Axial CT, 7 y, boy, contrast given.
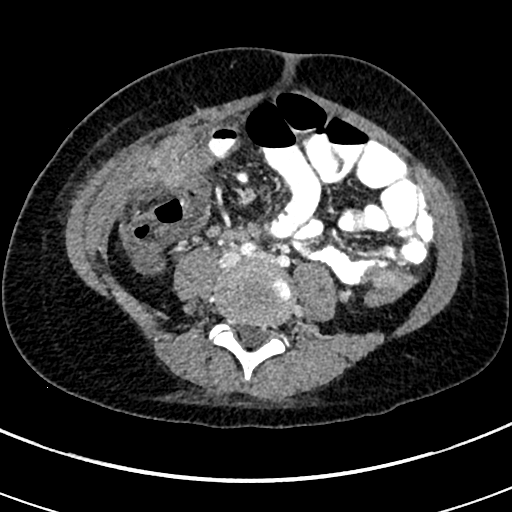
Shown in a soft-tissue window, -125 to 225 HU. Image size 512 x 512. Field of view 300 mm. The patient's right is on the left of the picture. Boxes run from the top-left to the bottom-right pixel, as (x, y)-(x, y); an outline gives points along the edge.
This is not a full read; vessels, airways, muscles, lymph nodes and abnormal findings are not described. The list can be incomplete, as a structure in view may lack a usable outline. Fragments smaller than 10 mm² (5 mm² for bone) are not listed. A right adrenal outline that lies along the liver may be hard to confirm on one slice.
Structures:
| Organ or tissue | Where |
|---|---|
| Small intestine | outline (282, 90) (302, 92) (370, 133) (403, 160) (419, 181) (434, 223) (432, 260) (428, 272) (401, 297) (392, 285) (346, 285) (325, 264) (301, 256) (288, 239) (273, 237) (265, 231) (287, 205) (292, 191) (268, 165) (259, 148) (247, 142) (208, 169) (212, 207) (209, 220) (200, 232) (168, 248) (151, 241) (141, 241) (128, 248) (123, 245) (119, 231) (122, 207) (143, 166) (165, 137) (195, 124) (234, 116) with a hole (354, 165) (358, 178) (365, 185) (386, 187) (380, 194) (384, 208) (382, 210) (372, 203) (363, 210) (345, 207) (337, 226) (347, 231) (376, 229) (384, 232) (394, 226) (404, 245) (391, 261) (352, 259) (333, 244) (326, 244) (314, 253) (309, 250) (324, 229) (323, 222) (313, 214) (321, 197) (322, 185) (341, 179); outline (238, 170) (245, 170) (247, 172) (250, 183) (257, 196) (254, 201) (245, 206) (241, 205) (240, 197) (233, 188) (238, 181) (234, 173) |
| Large intestine | outline (139, 244) (152, 244) (158, 246) (165, 253) (166, 256) (165, 268) (151, 275) (144, 275) (135, 272) (130, 265) (129, 256) (132, 249); outline (384, 288) (393, 288) (397, 292) (397, 299) (391, 303) (378, 307) (367, 307) (364, 304) (363, 297) (365, 293) |
| Bones | outline (220, 324) (225, 324) (228, 326) (228, 330) (232, 333) (233, 338) (241, 348) (248, 353) (257, 351) (272, 339) (279, 340) (284, 345) (284, 350) (280, 353) (273, 354) (259, 362) (252, 369) (249, 378) (246, 379) (244, 376) (244, 368) (236, 355) (226, 347) (214, 343) (214, 339) (210, 338) (209, 336) (212, 329); (274, 281)-(289, 299) |
| Skin surface | outline (243, 46) (339, 54) (369, 62) (412, 90) (454, 139) (483, 190) (510, 275) (510, 326) (493, 359) (476, 375) (445, 391) (380, 415) (286, 429) (218, 429) (142, 419) (93, 405) (46, 381) (19, 353) (1, 318) (1, 263) (28, 192) (63, 140) (89, 112) (137, 78) (187, 56) |